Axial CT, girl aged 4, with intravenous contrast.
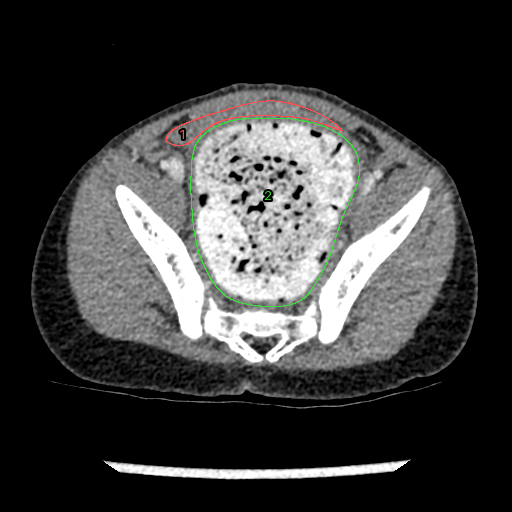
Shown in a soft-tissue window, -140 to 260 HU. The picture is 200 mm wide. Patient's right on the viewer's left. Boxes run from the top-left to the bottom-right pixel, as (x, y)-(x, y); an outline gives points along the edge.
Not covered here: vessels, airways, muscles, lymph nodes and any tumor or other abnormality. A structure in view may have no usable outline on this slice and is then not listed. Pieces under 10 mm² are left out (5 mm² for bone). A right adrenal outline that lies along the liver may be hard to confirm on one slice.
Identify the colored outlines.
1: urinary bladder
2: rectum
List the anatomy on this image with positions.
- Urinary bladder: outline (266, 100) (288, 102) (308, 108) (327, 117) (342, 130) (300, 117) (250, 115) (219, 121) (183, 145) (174, 145) (166, 141) (167, 134) (181, 124) (242, 104); 3.7 cm²
- Rectum: outline (256, 117) (291, 118) (325, 126) (352, 145) (359, 163) (357, 184) (321, 274) (304, 298) (283, 306) (251, 305) (225, 296) (212, 282) (202, 263) (193, 230) (190, 176) (196, 142) (214, 126) (230, 120); 39.2 cm²
- Bones: outline (119, 185) (129, 188) (141, 199) (175, 232) (185, 246) (204, 285) (200, 336) (193, 339) (182, 331) (167, 286) (123, 216) (115, 195); outline (210, 298) (219, 310) (227, 313) (264, 311) (294, 317) (302, 316) (313, 302) (316, 313) (312, 317) (315, 319) (316, 333) (295, 345) (275, 361) (270, 361) (266, 358) (266, 354) (282, 338) (281, 334) (261, 336) (242, 331) (239, 334) (240, 338) (262, 357) (260, 361) (252, 362) (231, 349) (225, 341) (207, 333) (204, 329) (204, 317) (210, 308); outline (424, 187) (429, 189) (429, 193) (417, 221) (368, 278) (351, 305) (337, 337) (330, 342) (322, 342) (318, 337) (321, 327) (319, 295) (344, 252) (354, 242) (388, 220)
- Skin surface: outline (250, 82) (302, 85) (343, 98) (408, 137) (447, 171) (461, 198) (473, 237) (477, 301) (469, 335) (446, 367) (428, 377) (379, 393) (341, 400) (302, 401) (259, 396) (199, 397) (105, 386) (76, 376) (51, 352) (34, 316) (31, 277) (44, 226) (69, 181) (102, 146) (140, 120) (194, 96)